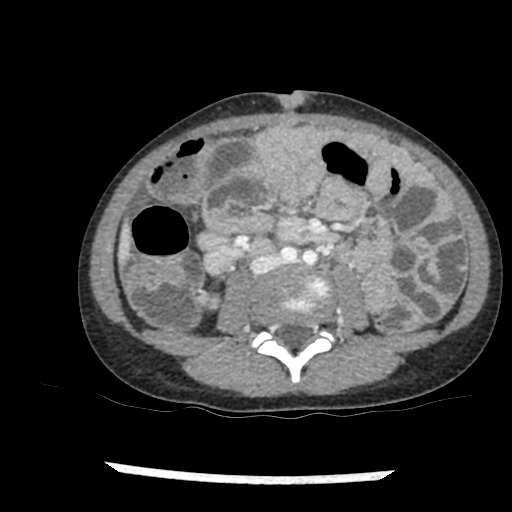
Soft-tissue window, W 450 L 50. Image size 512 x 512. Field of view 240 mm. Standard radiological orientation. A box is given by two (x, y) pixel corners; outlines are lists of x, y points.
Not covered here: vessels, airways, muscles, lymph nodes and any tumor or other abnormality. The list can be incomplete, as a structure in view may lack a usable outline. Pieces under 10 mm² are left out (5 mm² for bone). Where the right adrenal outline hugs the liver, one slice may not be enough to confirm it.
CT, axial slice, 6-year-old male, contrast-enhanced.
Structures:
Liver: (118, 216)-(130, 263). Small intestine: outline (304, 123) (348, 128) (389, 140) (407, 151) (413, 160) (423, 163) (451, 195) (465, 227) (470, 269) (461, 293) (443, 316) (429, 323) (402, 296) (395, 297) (376, 314) (369, 313) (357, 274) (332, 256) (336, 245) (331, 241) (311, 247) (283, 244) (242, 259) (222, 277) (214, 277) (207, 272) (203, 253) (194, 242) (194, 219) (181, 206) (196, 181) (207, 147) (214, 140) (241, 136) (259, 128). Large intestine: outline (193, 136) (206, 136) (209, 141) (189, 191) (183, 199) (171, 204) (187, 217) (191, 234) (189, 246) (199, 255) (204, 270) (204, 281) (199, 290) (203, 314) (192, 330) (176, 332) (154, 327) (135, 312) (124, 294) (118, 267) (131, 252) (132, 215) (146, 205) (161, 201) (146, 190) (149, 170) (162, 156); (371, 297)-(425, 334). The right kidney is at (205, 293)-(220, 310). The skeleton is at outline (323, 331) (330, 334) (333, 338) (333, 340) (330, 341) (329, 349) (315, 353) (300, 368) (299, 380) (297, 382) (292, 381) (292, 375) (289, 368) (281, 360) (273, 355) (260, 353) (258, 351) (259, 346) (258, 345) (254, 347) (252, 345) (252, 342) (260, 333) (266, 332) (271, 336) (270, 338) (272, 340) (283, 347) (293, 358) (295, 358) (311, 343) (313, 343) (318, 338) (322, 338) (323, 336) (321, 335) (321, 332); (286, 300)-(311, 308); (309, 278)-(327, 295). The outer skin contour is at outline (304, 90) (347, 96) (397, 118) (441, 148) (473, 184) (491, 217) (501, 253) (501, 297) (489, 339) (476, 359) (442, 387) (413, 399) (374, 407) (254, 415) (167, 402) (134, 389) (100, 360) (86, 335) (80, 313) (80, 249) (100, 198) (116, 174) (140, 149) (194, 112) (238, 94).